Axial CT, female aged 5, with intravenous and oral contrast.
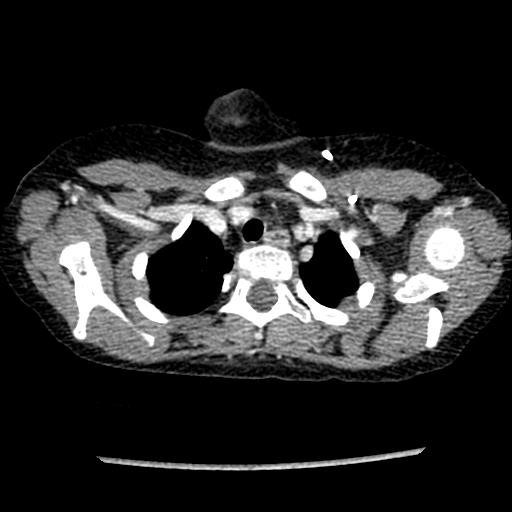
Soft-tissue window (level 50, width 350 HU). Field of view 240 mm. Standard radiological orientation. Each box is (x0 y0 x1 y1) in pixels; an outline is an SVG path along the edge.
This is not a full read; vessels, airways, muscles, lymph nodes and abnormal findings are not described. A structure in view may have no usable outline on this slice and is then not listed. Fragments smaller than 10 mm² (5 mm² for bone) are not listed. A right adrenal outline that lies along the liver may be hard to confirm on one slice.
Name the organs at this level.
Right lung, vertebral canal, esophagus and left lung.
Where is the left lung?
Outline M330 232L335 235L351 261L356 286L351 292L338 297L333 303L325 304L321 303L309 292L300 269L313 258L317 244Z.
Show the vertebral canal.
At (249 281 275 309).
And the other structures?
Right lung: outline M195 225L204 228L219 241L221 252L231 258V266L221 275V286L217 294L204 307L192 313H172L160 307L153 299L148 265L152 258L178 242Z
Esophagus: (263 229 290 245)
Bone: outline M84 241L88 243L90 257L96 268L102 292L121 311L123 316L118 315L104 305L96 304L88 312L85 324V336L79 338L74 334L79 319V309L74 291L75 283L68 268L60 263V256L66 247Z; (132 253 147 278); (136 297 165 323); (147 336 153 342); (171 215 191 237); (205 177 243 200); outline M241 278L250 283L245 300L259 313L268 312L276 303L278 300L276 288L281 283L285 285L295 300L307 307L308 305L298 295L296 285L300 281L306 292L316 302L327 308L339 310L346 316V320L339 325L330 324L316 319L310 311V320L307 322L292 313H285L258 325L237 313L221 311L222 307L232 299L238 281Z; (223 275 230 290); (239 245 291 279); (290 172 325 200); (341 233 359 258); (358 283 373 307); (394 274 404 281); (395 273 447 302); (425 227 463 269); (426 308 442 347)
Body surface (skin): outline M236 90L258 94L281 113L317 134L381 132L414 140L459 163L509 210L510 297L452 362L435 371L393 383L229 379L118 369L94 363L69 350L1 279V212L23 177L51 151L82 134L120 124H150L193 132L217 98Z